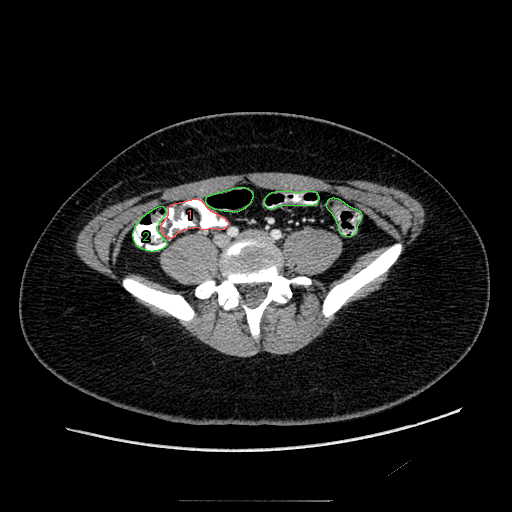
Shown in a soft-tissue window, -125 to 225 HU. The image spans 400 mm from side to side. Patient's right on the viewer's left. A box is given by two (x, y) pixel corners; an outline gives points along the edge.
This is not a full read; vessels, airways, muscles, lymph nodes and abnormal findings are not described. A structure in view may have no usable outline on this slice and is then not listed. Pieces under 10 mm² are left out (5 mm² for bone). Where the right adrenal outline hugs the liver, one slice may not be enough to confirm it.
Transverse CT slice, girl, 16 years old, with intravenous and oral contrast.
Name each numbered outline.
1: small intestine
2: large intestine
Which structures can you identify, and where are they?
Large intestine: outline (158, 206) (163, 206) (166, 209) (165, 215) (157, 226) (158, 232) (166, 241) (166, 245) (158, 250) (145, 250) (138, 247) (135, 244) (132, 233) (135, 225) (140, 218); outline (237, 187) (248, 188) (251, 190) (253, 194) (250, 203) (245, 208) (239, 211) (232, 212) (214, 209) (206, 204) (206, 196); outline (275, 191) (315, 191) (317, 192) (319, 199) (317, 203) (313, 205) (281, 205) (273, 208) (267, 208) (263, 202) (264, 199) (269, 193); outline (332, 197) (340, 199) (349, 206) (361, 212) (361, 219) (353, 235) (345, 236) (340, 233) (334, 217) (326, 207) (327, 200)
Small intestine: outline (191, 199) (201, 200) (211, 211) (224, 217) (228, 221) (227, 227) (224, 229) (200, 229) (198, 227) (188, 228) (181, 230) (171, 238) (167, 238) (163, 234) (160, 226) (168, 214) (168, 207) (172, 204)
Bones: outline (127, 279) (136, 281) (146, 287) (157, 291) (167, 294) (179, 295) (183, 298) (193, 311) (192, 316) (187, 320) (181, 319) (139, 298) (124, 286) (124, 281); outline (271, 267) (276, 269) (279, 276) (287, 280) (305, 277) (311, 282) (306, 284) (291, 281) (288, 285) (291, 296) (282, 295) (285, 302) (282, 303) (272, 299) (262, 312) (258, 323) (259, 332) (255, 336) (250, 329) (244, 307) (254, 309) (259, 306) (267, 297) (268, 290) (272, 284) (270, 281) (231, 282) (237, 290) (238, 295) (236, 297) (238, 303) (229, 309) (225, 309) (219, 303) (218, 293) (215, 290) (208, 297) (204, 298) (196, 294) (197, 287) (206, 281) (212, 281) (217, 287) (223, 282) (228, 281) (230, 275) (238, 273) (240, 275) (244, 274) (247, 277) (249, 274) (254, 272) (258, 273) (263, 269) (265, 270); (228, 243)-(244, 254); outline (395, 245) (399, 245) (400, 252) (391, 265) (383, 273) (356, 290) (339, 308) (327, 316) (323, 311) (323, 306) (324, 301) (331, 290) (338, 284) (353, 277)
Skin surface: outline (227, 112) (299, 114) (335, 122) (372, 136) (420, 165) (461, 207) (485, 249) (489, 268) (489, 302) (483, 325) (471, 348) (428, 389) (384, 411) (335, 423) (295, 427) (191, 425) (163, 421) (100, 401) (60, 380) (36, 358) (20, 324) (20, 285) (30, 253) (58, 209) (98, 170) (138, 140) (178, 122)